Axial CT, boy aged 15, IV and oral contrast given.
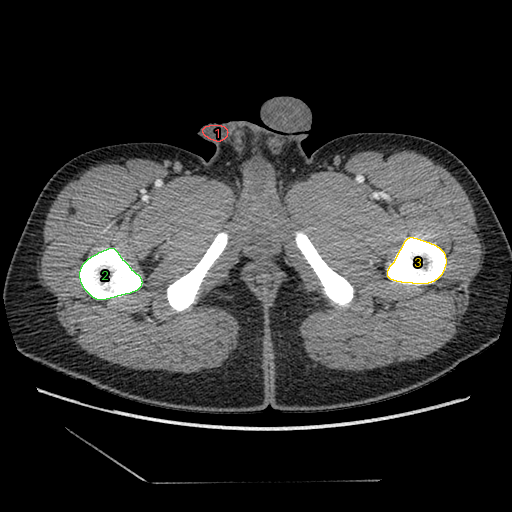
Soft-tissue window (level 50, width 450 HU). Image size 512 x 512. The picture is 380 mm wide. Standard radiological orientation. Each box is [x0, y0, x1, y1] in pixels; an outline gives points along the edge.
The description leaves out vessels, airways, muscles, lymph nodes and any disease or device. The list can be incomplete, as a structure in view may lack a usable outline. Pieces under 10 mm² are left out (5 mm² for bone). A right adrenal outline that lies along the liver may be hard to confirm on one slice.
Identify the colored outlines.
1: gonad (testis)
2: right proximal femur
3: left proximal femur
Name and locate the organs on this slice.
| Structure | Location |
|---|---|
| Right proximal femur | outline 108,248 114,248 118,252 131,269 140,276 142,283 137,290 130,293 106,299 96,299 83,288 79,278 79,271 82,264 88,258 |
| Gonad (testis) | outline 209,125 224,126 228,132 227,136 220,141 208,138 203,134 202,129 205,126 |
| Left proximal femur | outline 409,237 434,244 444,252 446,258 444,270 434,281 428,283 401,282 390,279 387,276 389,266 394,261 404,241 |
| Other bones | outline 221,233 227,236 225,247 203,277 193,301 186,308 179,311 176,310 171,306 168,300 168,288 197,265 216,236; outline 299,233 304,234 325,263 349,283 353,292 351,299 348,302 340,305 326,294 318,276 297,245 296,237 |
| Outer skin contour | outline 277,97 295,98 308,108 310,123 303,143 309,151 343,136 383,132 423,138 443,147 464,164 510,241 510,293 495,340 485,350 443,376 402,395 348,409 311,413 287,413 274,409 255,413 192,413 163,409 114,395 27,357 14,338 2,289 32,209 54,174 81,154 118,144 153,142 208,156 212,146 196,134 201,126 254,122 263,105 |